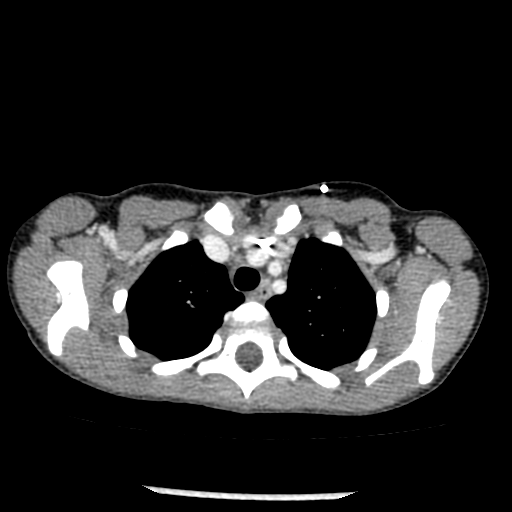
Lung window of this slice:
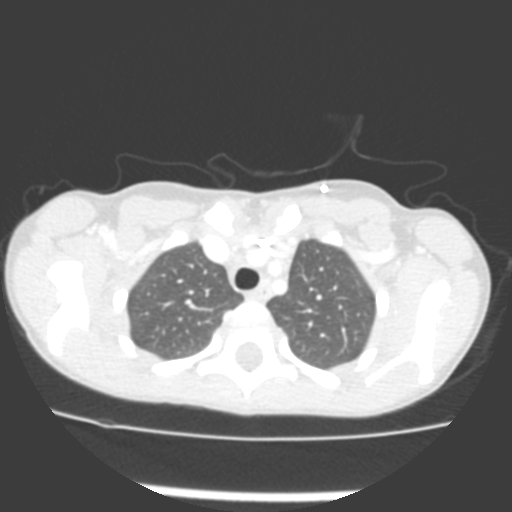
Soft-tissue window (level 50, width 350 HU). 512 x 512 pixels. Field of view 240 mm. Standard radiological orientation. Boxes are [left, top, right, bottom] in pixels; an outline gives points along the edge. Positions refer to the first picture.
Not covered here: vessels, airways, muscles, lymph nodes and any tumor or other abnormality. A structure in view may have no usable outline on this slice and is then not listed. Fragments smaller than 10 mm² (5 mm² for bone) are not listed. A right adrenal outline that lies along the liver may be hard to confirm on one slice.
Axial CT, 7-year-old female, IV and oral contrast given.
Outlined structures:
| Structure | Location |
|---|---|
| Right lung | outline 193,241 201,246 210,260 225,268 231,285 243,295 243,300 223,314 221,324 201,350 186,357 162,359 138,347 132,340 126,309 128,294 161,253 |
| Spinal canal | outline 244,343 254,344 261,351 262,358 260,364 251,370 244,369 236,362 237,349 |
| Esophagus | [255, 278, 271, 298] |
| Left lung | outline 309,238 343,249 375,296 375,317 365,347 355,359 328,369 306,363 292,352 287,336 266,306 272,297 283,294 288,288 288,272 298,243 |
| Bones | outline 62,261 75,261 82,266 81,279 88,306 89,321 86,329 76,325 72,326 65,333 61,343 61,353 56,355 50,350 48,345 47,327 50,319 62,304 62,294 48,277 47,272 55,263; [113, 289, 127, 312]; [119, 335, 135, 356]; outline 216,334 219,336 221,340 220,348 217,351 196,360 189,367 184,368 177,373 169,375 157,374 152,369 154,365 161,362 168,362 195,356 209,346; [163, 230, 187, 249]; outline 247,329 261,330 269,335 279,364 281,366 292,366 296,371 294,379 286,376 269,377 258,384 246,397 242,389 228,376 216,372 200,374 197,370 200,363 216,359 223,351 226,340 231,335 with a hole 247,340 254,341 262,349 263,354 262,364 252,372 244,371 234,360 237,346; outline 218,202 224,204 227,207 232,217 231,227 233,232 231,234 228,235 218,231 208,223 204,217 205,214; outline 248,302 256,302 260,304 267,313 266,317 260,321 252,320 245,324 242,321 236,321 231,313 243,304; outline 293,204 297,206 301,217 298,223 293,228 285,233 281,233 276,230 277,220 283,215 285,209; outline 283,337 285,338 290,352 299,361 313,368 333,374 339,380 339,383 335,387 325,387 303,372 296,364 280,352 279,343; [323, 231, 341, 244]; [356, 348, 376, 371]; outline 440,281 444,281 450,287 450,291 438,311 438,320 435,323 434,346 431,358 432,378 426,383 420,383 418,380 420,373 418,363 412,359 407,359 388,369 370,384 366,384 365,380 367,377 399,356 410,345 415,334 417,312 421,298 430,285; [376, 290, 388, 316] |
| Skin surface | outline 326,181 368,184 404,206 446,214 469,235 485,263 487,303 472,341 438,386 401,407 363,416 252,414 113,395 77,381 45,359 28,337 10,301 4,266 15,233 32,214 65,194 106,194 146,183 270,192 |